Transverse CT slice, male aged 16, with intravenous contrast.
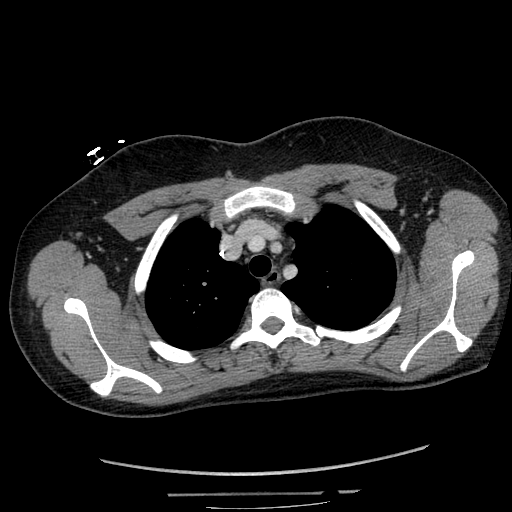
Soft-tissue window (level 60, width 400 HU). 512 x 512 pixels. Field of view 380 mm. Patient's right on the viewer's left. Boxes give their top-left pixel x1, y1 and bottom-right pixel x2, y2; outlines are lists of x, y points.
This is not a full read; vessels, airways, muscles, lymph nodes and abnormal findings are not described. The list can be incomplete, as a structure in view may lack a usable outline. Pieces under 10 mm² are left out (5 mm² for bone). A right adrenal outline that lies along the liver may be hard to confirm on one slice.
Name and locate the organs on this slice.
Spinal canal at x1=263 y1=317 x2=281 y2=332. The right lung is at outline [188, 220, 199, 220, 216, 230, 219, 233, 219, 256, 226, 262, 238, 264, 259, 285, 248, 297, 234, 331, 215, 345, 198, 349, 184, 349, 167, 341, 146, 310, 146, 290, 154, 263, 173, 232]. Left lung at outline [327, 206, 338, 206, 362, 220, 386, 246, 395, 265, 391, 299, 369, 322, 355, 329, 336, 329, 315, 321, 282, 290, 282, 285, 298, 274, 298, 266, 294, 262, 296, 240, 288, 227, 291, 224, 306, 226]. Esophagus: x1=264 y1=271 x2=279 y2=285. Bones at outline [68, 298, 76, 298, 84, 303, 95, 337, 108, 357, 118, 365, 128, 367, 150, 377, 160, 386, 161, 390, 159, 392, 154, 390, 146, 383, 128, 376, 120, 376, 116, 378, 110, 391, 106, 395, 98, 393, 91, 387, 92, 383, 98, 382, 105, 377, 107, 373, 107, 363, 102, 352, 94, 341, 86, 321, 80, 315, 68, 313, 64, 309, 64, 303]; outline [174, 216, 176, 219, 169, 231, 165, 235, 155, 255, 145, 284, 139, 291, 137, 291, 135, 289, 134, 284, 136, 273, 146, 249, 161, 224]; outline [158, 341, 187, 352, 193, 358, 193, 360, 186, 363, 180, 363, 166, 359, 160, 355, 151, 345, 151, 342]; outline [257, 186, 273, 188, 291, 194, 294, 203, 293, 209, 286, 212, 282, 209, 270, 205, 255, 205, 239, 211, 234, 216, 229, 217, 226, 214, 224, 208, 224, 200, 229, 196, 233, 196, 248, 188]; outline [268, 289, 280, 292, 291, 305, 291, 315, 294, 321, 301, 326, 310, 328, 316, 336, 318, 335, 316, 332, 318, 326, 330, 331, 354, 332, 374, 324, 397, 307, 400, 310, 393, 323, 383, 333, 366, 342, 351, 343, 333, 336, 323, 335, 319, 339, 319, 343, 314, 345, 299, 337, 288, 336, 274, 347, 261, 341, 250, 340, 232, 348, 232, 343, 252, 327, 254, 298, 260, 292] with a hole [271, 315, 278, 317, 285, 323, 274, 335, 259, 327]; outline [357, 202, 369, 208, 383, 222, 398, 243, 398, 251, 395, 251, 368, 223, 358, 211, 356, 206]; outline [467, 250, 473, 253, 474, 259, 458, 274, 455, 286, 456, 298, 453, 308, 453, 319, 457, 330, 471, 340, 470, 345, 463, 351, 460, 351, 457, 348, 456, 339, 454, 336, 447, 330, 439, 330, 432, 334, 414, 352, 405, 369, 403, 370, 400, 366, 410, 350, 421, 339, 439, 325, 446, 316, 451, 303, 453, 290, 451, 270, 452, 262, 458, 254]. Skin surface at outline [328, 116, 369, 120, 449, 152, 477, 170, 503, 200, 510, 218, 510, 293, 495, 344, 481, 369, 419, 389, 340, 391, 296, 399, 215, 405, 158, 417, 116, 417, 82, 409, 60, 398, 40, 379, 16, 341, 9, 309, 18, 242, 26, 225, 40, 209, 83, 176, 98, 158, 126, 144, 173, 134, 248, 142, 297, 122].